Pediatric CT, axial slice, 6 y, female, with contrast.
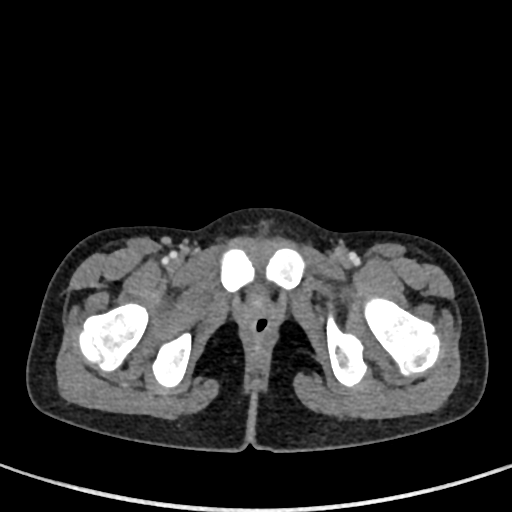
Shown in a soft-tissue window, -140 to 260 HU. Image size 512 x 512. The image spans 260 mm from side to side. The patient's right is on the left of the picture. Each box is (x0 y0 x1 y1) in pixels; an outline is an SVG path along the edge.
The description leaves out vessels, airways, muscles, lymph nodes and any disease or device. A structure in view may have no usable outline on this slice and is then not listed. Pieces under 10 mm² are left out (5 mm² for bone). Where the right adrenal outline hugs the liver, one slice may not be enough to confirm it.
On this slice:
Right proximal femur: outline M132 304L139 305L146 310L147 322L145 328L139 339L119 363L112 369H106L90 359L81 349L80 337L85 323L90 317L106 314Z
Urinary bladder: (247 282 271 293)
Rectum: (252 316 269 346)
Left proximal femur: outline M373 299L389 301L434 327L438 347L435 359L428 367L415 373L404 372L373 333L366 320L365 307Z
Other bones: (153 334 191 386); (222 250 253 291); (266 248 303 288); (326 319 365 385)
Outer skin contour: outline M257 207L293 212L333 230L412 234L445 249L465 272L483 318L488 370L485 388L474 408L452 423L423 433L360 447L306 453L253 449L213 453L158 447L80 429L37 408L26 385L28 352L46 288L74 246L91 234L109 228H196L230 212Z